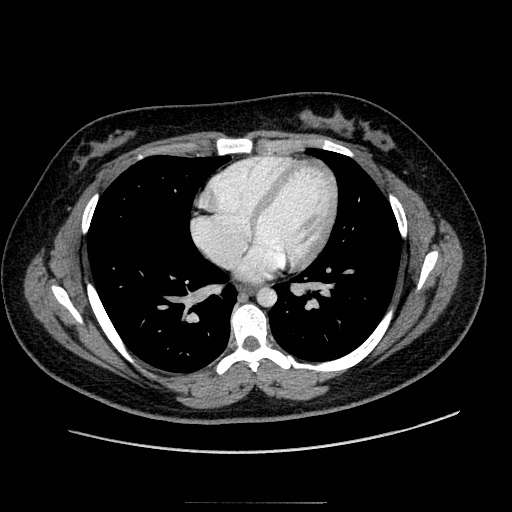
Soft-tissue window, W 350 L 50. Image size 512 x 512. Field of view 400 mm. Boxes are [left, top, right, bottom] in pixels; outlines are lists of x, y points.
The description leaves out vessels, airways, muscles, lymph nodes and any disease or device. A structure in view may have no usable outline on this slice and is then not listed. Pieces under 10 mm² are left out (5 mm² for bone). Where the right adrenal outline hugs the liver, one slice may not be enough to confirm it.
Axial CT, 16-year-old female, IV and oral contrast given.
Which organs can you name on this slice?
Spinal canal, right lung, left lung, heart, esophagus, right breast and left breast.
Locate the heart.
Outline 264,153 300,155 323,162 333,175 337,196 333,224 321,249 302,270 275,279 243,277 220,267 201,253 190,230 192,204 206,179 235,159.
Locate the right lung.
Outline 151,156 228,158 198,187 189,210 189,235 193,245 205,260 226,276 226,280 206,283 192,290 188,287 190,281 185,279 185,294 161,292 159,296 166,302 155,307 167,310 170,303 181,304 179,321 196,324 200,316 193,307 211,296 222,300 222,294 228,288 236,292 229,314 229,336 225,347 208,363 192,371 157,367 138,356 123,341 100,298 88,256 88,231 100,197 122,173 with a hole 169,273 177,279 170,281 167,276.
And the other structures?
Spinal canal: outline 248,337 254,337 258,341 259,345 256,349 247,350 244,348 243,343 245,339
Left lung: outline 313,150 347,156 372,180 393,213 400,241 395,282 381,318 355,348 321,361 304,359 287,351 276,340 270,326 270,311 278,301 277,284 286,283 285,289 294,296 310,295 303,304 306,311 324,310 316,295 331,298 332,291 336,289 336,280 310,281 306,275 296,278 326,246 338,215 336,175 323,159 312,153 with a hole 348,267 356,272 342,275 341,272
Esophagus: [238, 284, 255, 295]
Right breast: outline 158,106 189,108 194,116 193,127 143,143 106,161 67,197 57,199 48,194 44,184 46,169 79,129 109,114
Left breast: outline 299,92 349,94 376,104 414,132 417,148 408,159 393,160 358,143 284,127 266,116 264,109 270,100
Skeleton: outline 53,286 59,287 64,290 71,305 79,314 81,318 80,322 57,299 52,289; outline 96,195 97,200 89,221 89,225 87,229 84,231 82,229 83,214 90,200; outline 88,286 91,286 97,294 105,313 119,337 121,346 129,356 130,360 126,358 117,349 100,325 88,297; outline 219,139 247,139 251,143 250,150 248,152 238,151 220,154 217,142; outline 247,304 256,307 265,318 265,345 267,347 286,357 291,357 297,364 311,366 323,365 346,356 358,348 388,315 389,320 385,331 374,347 358,362 344,369 322,371 308,367 295,367 292,364 288,368 283,368 271,359 263,357 257,361 258,365 255,371 249,366 249,362 238,360 222,373 218,373 219,363 238,348 253,352 261,346 258,339 252,334 247,335 240,345 236,341 232,317 236,310; outline 326,140 346,148 351,154 347,155 331,149 324,148 324,143; outline 391,196 399,202 405,215 405,235 403,235 399,229 396,216 390,202; outline 431,252 437,252 437,257 432,268 419,288 418,284 422,268 424,265 424,261 426,256
Outer skin contour: outline 292,92 349,93 384,108 431,148 463,188 483,232 485,284 475,317 453,351 416,381 363,405 299,419 229,425 174,423 133,415 88,397 43,371 27,355 12,330 1,292 0,260 14,221 61,146 89,122 115,112 148,106 233,102